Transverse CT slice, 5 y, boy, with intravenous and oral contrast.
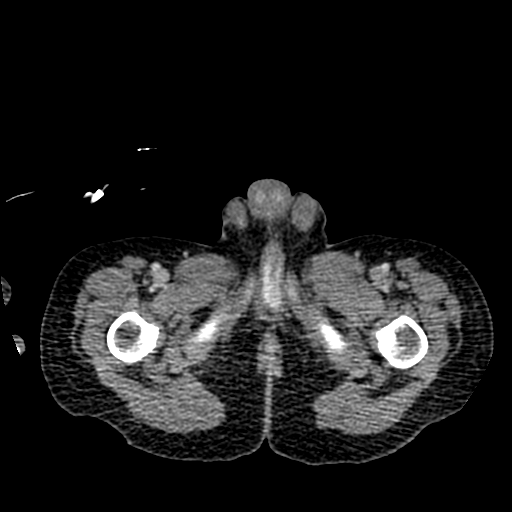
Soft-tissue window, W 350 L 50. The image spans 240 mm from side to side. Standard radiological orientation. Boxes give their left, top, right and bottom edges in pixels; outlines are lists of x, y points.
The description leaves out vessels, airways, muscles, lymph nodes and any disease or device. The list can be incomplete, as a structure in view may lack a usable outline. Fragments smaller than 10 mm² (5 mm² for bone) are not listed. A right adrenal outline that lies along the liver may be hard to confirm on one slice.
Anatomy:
Right proximal femur: left=106, top=312, right=157, bottom=362. The left proximal femur is at left=376, top=316, right=427, bottom=367. The other bones are at left=198, top=322, right=215, bottom=340; left=322, top=325, right=343, bottom=348. Skin surface: outline (263, 180) (281, 182) (311, 197) (320, 206) (328, 229) (338, 238) (373, 234) (420, 240) (442, 248) (465, 265) (487, 302) (493, 343) (485, 367) (462, 405) (388, 455) (361, 463) (324, 465) (302, 463) (268, 450) (223, 461) (160, 457) (136, 448) (106, 424) (74, 415) (60, 406) (44, 378) (38, 344) (46, 303) (64, 265) (89, 246) (119, 238) (165, 236) (208, 240) (218, 231) (227, 205).